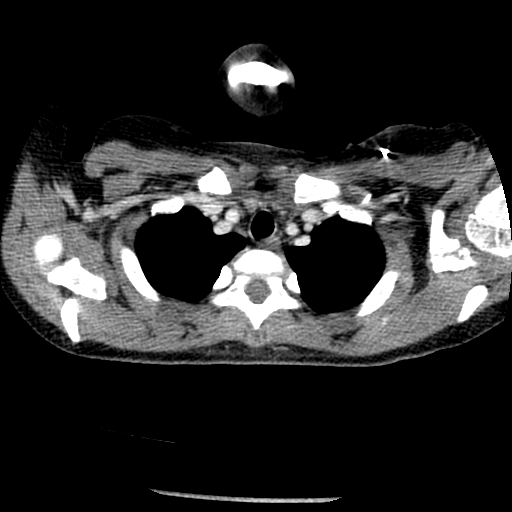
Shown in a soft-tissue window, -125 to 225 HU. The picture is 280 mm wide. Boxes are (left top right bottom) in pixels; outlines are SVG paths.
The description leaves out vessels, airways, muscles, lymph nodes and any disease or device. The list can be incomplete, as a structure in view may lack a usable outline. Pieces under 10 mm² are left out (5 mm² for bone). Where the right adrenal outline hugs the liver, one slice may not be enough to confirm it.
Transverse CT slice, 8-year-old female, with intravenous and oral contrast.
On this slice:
Vertebral canal: (245 280 269 302)
Right lung: outline M183 208L198 211L208 220L216 236L237 234L243 239V246L222 265L211 288L194 300L159 291L146 277L136 249L138 234L146 224L157 216L176 214Z
Left lung: outline M332 218L366 226L381 245L383 267L372 287L356 303L331 311H318L303 297L298 274L286 252L293 246H308L314 230Z
Esophagus: (257 235 280 251)
Bone: (35 235 61 265); outline M73 258H77L79 260V264L89 273L102 279L104 282V290L106 296L103 299L99 300L84 296L80 293H76L64 285L55 284L48 280L47 274L49 272L59 266H62Z; (60 299 80 341); outline M123 250L130 251L137 258L141 271L157 298L155 300L148 298L140 293L130 281L123 266Z; (151 197 183 214); (198 168 230 194); outline M251 250H264L281 260L282 269L280 271H271L269 275H275L280 278L283 289L298 304L297 307L286 309L281 307L272 311L256 328L246 314L237 306L218 305L213 301L216 296L225 292L239 275H244L249 279L244 284L243 291L253 304H261L271 293L267 282V273L259 274L254 271L251 273L240 271L234 266L235 262Z; (214 266 232 288); (229 61 287 87); (286 272 299 292); (295 174 337 202); (340 206 371 223); outline M390 272L396 273L397 276L393 282V288L389 296L377 309L368 314L360 315V311L368 296L380 279L385 274Z; outline M436 210L443 212V233L450 239H456L459 243V246L456 249L448 253L446 252L442 256L445 257L452 255L463 260L464 255H459L458 251L466 248L469 252V256L475 262L473 265H469L463 269L458 270L449 269L439 272L434 271L432 262L430 260V229L432 224V216Z; outline M477 285H482L486 289L487 293L484 299L466 319L459 320L458 318L466 295L473 287Z; (466 187 510 257)
Body surface (skin): outline M51 108L60 110L65 119L66 146L73 155L82 153L105 123L134 114L163 118L212 140L262 142L310 153L331 152L398 124H462L474 131L486 146L510 209V300L500 320L481 335L428 355L379 366L158 365L92 359L63 351L36 333L1 292V212L22 152L37 123Z; outline M249 44H262L272 48L283 58L291 72V100L282 112L272 117L259 118L244 112L224 94L218 82V73L225 59L238 48Z